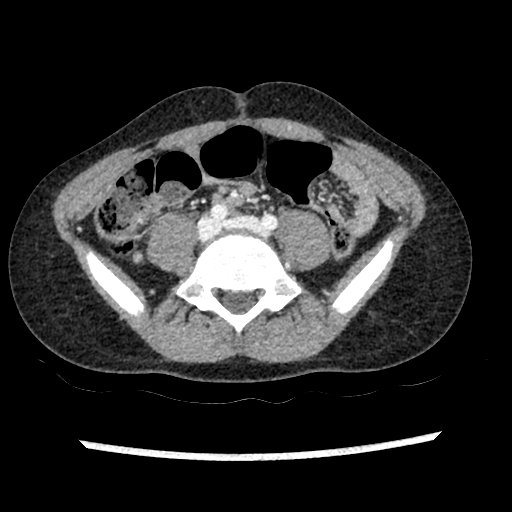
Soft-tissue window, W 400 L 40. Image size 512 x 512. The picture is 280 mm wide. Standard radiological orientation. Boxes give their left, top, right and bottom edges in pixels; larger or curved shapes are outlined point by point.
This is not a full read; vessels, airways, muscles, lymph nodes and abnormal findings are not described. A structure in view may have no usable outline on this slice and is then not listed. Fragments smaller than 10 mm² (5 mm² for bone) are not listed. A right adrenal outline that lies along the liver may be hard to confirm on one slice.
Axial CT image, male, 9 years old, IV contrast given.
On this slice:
The small intestine is at outline (195, 144) (197, 144) (197, 161) (207, 176) (221, 180) (246, 181) (258, 187) (258, 191) (245, 200) (240, 215) (231, 215) (228, 207) (222, 202) (212, 203) (211, 197) (218, 184) (202, 184) (175, 206) (156, 207) (154, 186) (158, 158) (164, 152) (179, 150); outline (335, 150) (341, 153) (363, 173) (377, 198) (378, 214) (375, 225) (359, 238) (357, 238) (348, 227) (342, 224) (328, 208) (331, 203) (334, 203) (349, 222) (354, 217) (358, 205) (356, 196) (350, 192) (347, 184) (331, 171) (335, 159). The large intestine is at outline (149, 156) (153, 159) (155, 168) (153, 210) (141, 233) (139, 249) (132, 256) (122, 258) (107, 249) (97, 236) (93, 226) (93, 213) (114, 181) (131, 165); outline (237, 123) (259, 129) (272, 141) (279, 138) (307, 140) (322, 142) (332, 148) (333, 163) (313, 182) (312, 196) (353, 235) (354, 250) (349, 258) (338, 260) (333, 256) (324, 218) (311, 209) (296, 205) (271, 187) (261, 165) (254, 173) (240, 178) (217, 178) (204, 171) (198, 159) (199, 146). Skeleton: outline (90, 252) (128, 287) (141, 302) (143, 308) (136, 315) (128, 312) (121, 307) (95, 279) (90, 270) (86, 257); outline (229, 235) (257, 238) (265, 243) (276, 255) (284, 272) (301, 290) (276, 311) (264, 308) (239, 331) (213, 310) (201, 310) (176, 292) (191, 275) (205, 249) (214, 241) with a hole (213, 287) (232, 290) (257, 287) (263, 288) (265, 293) (246, 313) (235, 315) (212, 295) (210, 289); outline (388, 240) (392, 243) (392, 246) (390, 258) (385, 267) (358, 301) (347, 311) (343, 313) (340, 312) (333, 306) (333, 303) (340, 293) (370, 262). Outer skin contour: outline (267, 82) (302, 84) (327, 94) (423, 161) (448, 188) (464, 218) (471, 245) (467, 292) (448, 330) (421, 354) (385, 369) (324, 371) (253, 383) (205, 382) (151, 373) (106, 373) (80, 367) (48, 350) (30, 331) (18, 311) (8, 269) (10, 241) (16, 221) (38, 183) (66, 160) (173, 94) (208, 86) (241, 91).